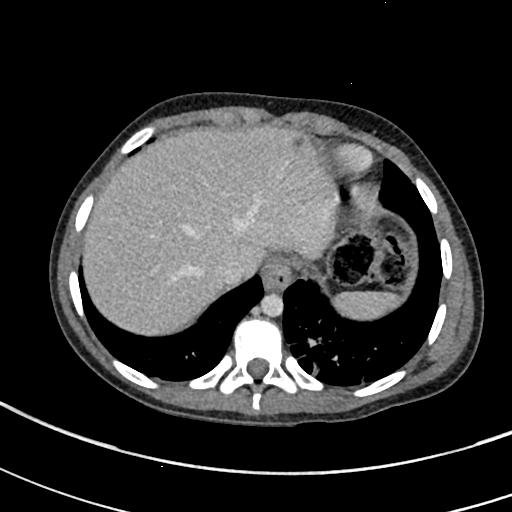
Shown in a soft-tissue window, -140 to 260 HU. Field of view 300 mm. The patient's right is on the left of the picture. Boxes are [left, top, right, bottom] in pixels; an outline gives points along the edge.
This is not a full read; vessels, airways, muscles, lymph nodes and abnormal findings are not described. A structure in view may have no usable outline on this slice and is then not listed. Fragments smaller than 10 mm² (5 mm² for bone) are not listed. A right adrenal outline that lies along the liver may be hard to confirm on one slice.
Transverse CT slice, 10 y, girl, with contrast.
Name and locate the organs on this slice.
Spinal canal: [247, 358, 268, 378]. The right lung is at outline 255,276 261,282 263,294 235,324 221,358 202,375 189,379 163,379 121,361 99,339 82,302 83,285 97,313 116,328 144,338 167,338 197,326 217,300. Left lung at outline 387,161 394,164 415,187 431,217 441,261 435,314 417,350 390,373 369,380 362,374 357,383 350,385 327,383 320,378 323,372 320,363 314,359 310,371 307,371 299,361 308,354 305,351 294,354 292,347 299,342 286,340 284,293 299,280 309,281 340,320 356,324 379,322 395,314 410,299 420,273 420,243 410,222 401,213 387,207 381,199 with a hole 316,334 334,341 311,350 301,343 307,335 with a hole 335,353 339,356 338,366 330,360. Heart at [330, 141, 380, 211]. Esophagus: [259, 263, 292, 292]. Liver at outline 257,126 281,126 304,132 333,178 337,189 334,229 322,254 311,260 287,249 270,251 251,275 221,290 189,322 168,335 140,335 108,320 97,309 86,287 82,253 94,205 116,169 142,149 170,136 191,131 235,132. Spleen: [334, 291, 401, 320]. Stomach: outline 276,253 294,254 312,263 315,266 315,268 311,270 305,268 296,270 288,263 281,261 264,262 264,260 269,256. The large intestine is at outline 355,227 391,230 406,241 412,258 412,276 405,288 393,290 374,281 345,287 329,279 326,272 326,255 341,235; [338, 181, 352, 210]. Bones: outline 72,272 74,272 77,276 79,294 81,299 81,315 76,309 69,288 69,277; outline 90,196 93,199 93,201 87,219 83,226 79,230 77,230 75,226 75,220 78,210 86,198; outline 114,361 119,362 139,372 153,382 156,386 145,387 133,382 119,372 114,365; outline 146,128 152,129 151,134 147,139 131,150 123,152 122,148 124,145 135,134; outline 226,356 228,356 231,359 231,365 219,377 213,386 198,389 193,388 190,385 190,383 193,380 205,375 216,367; outline 251,320 266,321 277,328 280,336 281,352 279,366 295,385 294,392 264,382 263,379 269,371 269,362 262,357 254,357 246,364 245,370 252,378 251,383 243,383 229,393 224,393 221,390 222,383 237,365 235,358 236,331 243,322; [253, 394, 260, 409]; outline 289,357 292,357 308,375 317,380 322,385 321,389 312,390 301,387 286,366 286,360; outline 401,371 404,372 403,376 389,387 369,395 360,396 355,394 355,392 358,390 361,390 378,380; outline 417,179 420,179 432,193 436,201 437,207 435,212 433,212 428,207 418,190 416,184; outline 443,304 445,306 445,316 443,323 436,338 430,343 430,330 438,309; [441, 239, 452, 277]. Skin surface: outline 197,92 244,92 358,106 392,122 420,148 465,219 477,251 483,284 483,323 479,343 465,371 451,385 425,399 350,423 308,423 288,427 235,425 179,417 146,407 105,381 76,353 58,323 50,294 50,250 62,210 85,172 134,119 164,100.